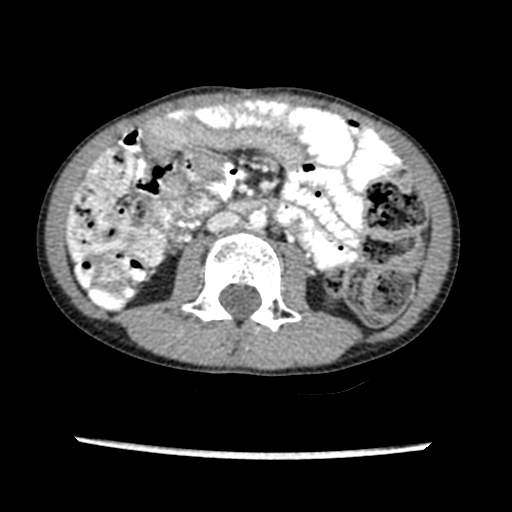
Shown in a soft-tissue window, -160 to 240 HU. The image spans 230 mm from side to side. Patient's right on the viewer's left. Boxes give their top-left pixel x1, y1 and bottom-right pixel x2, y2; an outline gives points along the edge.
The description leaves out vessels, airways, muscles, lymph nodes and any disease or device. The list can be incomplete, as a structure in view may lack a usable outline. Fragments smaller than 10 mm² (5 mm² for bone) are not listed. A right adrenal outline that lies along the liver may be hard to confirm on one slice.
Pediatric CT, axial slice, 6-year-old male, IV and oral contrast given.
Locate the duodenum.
At x1=228 y1=198 x2=273 y2=213.
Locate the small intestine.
Outline [242, 99, 296, 104, 350, 116, 378, 133, 401, 158, 400, 169, 371, 179, 362, 191, 361, 239, 350, 262, 331, 270, 319, 269, 294, 235, 276, 220, 285, 172, 273, 157, 263, 151, 217, 153, 238, 163, 247, 174, 197, 229, 173, 229, 164, 223, 154, 208, 138, 168, 140, 155, 122, 145, 119, 136, 167, 112].
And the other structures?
Large intestine: outline [110, 146, 124, 148, 137, 156, 137, 177, 150, 208, 162, 223, 166, 242, 164, 257, 148, 269, 147, 277, 136, 290, 134, 298, 116, 310, 99, 307, 84, 292, 66, 240, 66, 220, 73, 194, 92, 163]; outline [397, 171, 411, 178, 425, 198, 428, 211, 426, 248, 409, 302, 393, 321, 375, 326, 359, 317, 351, 305, 332, 290, 329, 277, 352, 264, 358, 256, 368, 184]
Left kidney: x1=325 y1=296 x2=336 y2=308
Bones: outline [239, 233, 252, 235, 269, 246, 274, 253, 274, 259, 280, 267, 281, 300, 288, 309, 296, 311, 300, 316, 297, 321, 281, 323, 273, 331, 253, 320, 251, 316, 262, 304, 261, 296, 255, 286, 241, 280, 229, 283, 218, 294, 218, 301, 229, 314, 229, 319, 205, 321, 182, 308, 185, 304, 194, 303, 203, 291, 206, 261, 214, 244, 219, 239]
Skin surface: outline [212, 85, 287, 86, 330, 94, 387, 119, 426, 150, 453, 197, 460, 244, 455, 275, 445, 301, 430, 324, 414, 339, 379, 358, 328, 373, 292, 376, 204, 373, 166, 367, 123, 353, 84, 332, 59, 309, 42, 278, 36, 247, 42, 202, 59, 167, 82, 140, 114, 118, 166, 94]